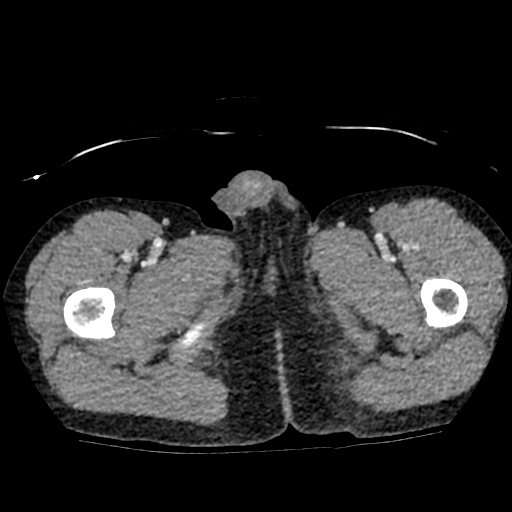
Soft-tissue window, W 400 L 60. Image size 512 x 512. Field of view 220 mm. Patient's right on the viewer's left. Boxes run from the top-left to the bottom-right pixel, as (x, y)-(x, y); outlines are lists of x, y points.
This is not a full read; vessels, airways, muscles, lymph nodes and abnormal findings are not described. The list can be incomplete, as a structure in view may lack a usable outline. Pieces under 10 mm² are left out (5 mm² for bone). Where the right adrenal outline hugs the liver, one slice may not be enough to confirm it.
Axial CT image, male, 7 years old, with intravenous contrast.
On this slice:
Gonads (testes): (216, 191)-(245, 213); (281, 194)-(297, 208)
Bones: outline (88, 287) (107, 288) (114, 296) (115, 307) (111, 317) (114, 334) (111, 337) (82, 337) (72, 331) (65, 322) (63, 308) (66, 300) (74, 292); (183, 325)-(201, 345); outline (433, 278) (449, 279) (460, 285) (466, 293) (466, 311) (459, 321) (451, 325) (435, 327) (429, 325) (425, 319) (426, 311) (420, 297) (420, 292) (423, 283) (427, 279)
Skin surface: outline (249, 171) (271, 176) (314, 208) (369, 190) (407, 185) (440, 186) (473, 200) (510, 234) (511, 272) (507, 299) (510, 304) (481, 375) (448, 420) (428, 429) (388, 437) (289, 433) (255, 445) (189, 448) (87, 435) (71, 428) (52, 409) (26, 367) (1, 299) (2, 288) (12, 268) (35, 233) (64, 208) (98, 197) (174, 202) (211, 216) (225, 184)